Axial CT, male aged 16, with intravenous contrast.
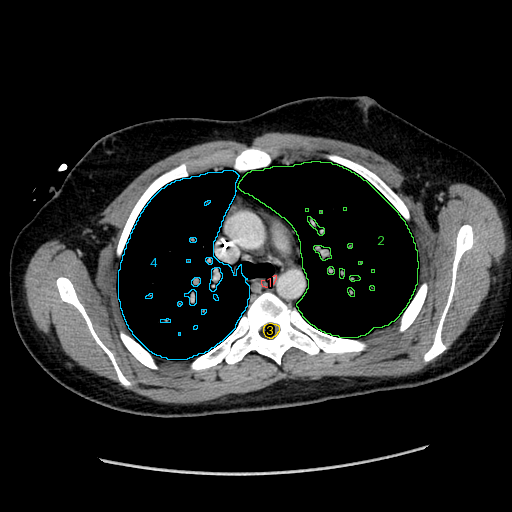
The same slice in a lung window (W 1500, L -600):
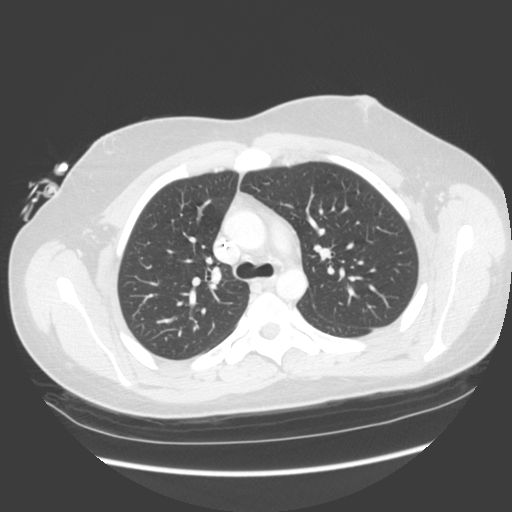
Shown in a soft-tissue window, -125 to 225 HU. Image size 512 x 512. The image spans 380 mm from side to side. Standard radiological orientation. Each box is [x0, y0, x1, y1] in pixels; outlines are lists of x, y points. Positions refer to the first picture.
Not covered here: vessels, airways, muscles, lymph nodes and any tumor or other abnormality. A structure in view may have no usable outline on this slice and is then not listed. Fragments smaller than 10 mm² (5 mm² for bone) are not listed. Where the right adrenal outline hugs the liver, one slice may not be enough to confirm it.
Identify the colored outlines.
1: esophagus
2: left lung
3: vertebral canal
4: right lung
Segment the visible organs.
- Right lung: outline 223,170 233,170 239,176 235,195 213,242 213,255 228,264 234,275 241,264 241,272 249,285 247,306 235,328 208,351 187,359 167,359 149,351 126,324 118,299 118,270 122,255 140,213 161,188 175,180 with a hole 215,267 220,269 222,277 212,291 209,284 211,270 with a hole 195,277 200,279 196,286 191,283 with a hole 192,289 196,292 193,305 184,295
- Left lung: outline 311,161 337,164 366,180 398,212 415,243 417,284 409,302 394,321 374,327 365,335 331,335 317,329 302,316 296,303 306,291 308,280 302,268 296,232 283,217 237,187 251,170 with a hole 308,216 324,229 321,235 309,223 with a hole 315,245 328,247 331,257 323,260 313,248
- Esophagus: [261, 275, 276, 287]
- Vertebral canal: [263, 323, 279, 338]
- Bone: outline 61,277 67,278 72,284 76,297 89,318 93,330 99,340 113,355 116,365 122,375 129,382 128,384 124,384 120,381 110,357 95,340 81,312 73,304 64,301 61,298 56,283 57,280; outline 182,165 185,166 185,171 187,174 168,181 152,194 137,214 123,247 121,251 118,252 118,244 126,222 140,198 156,180; outline 122,334 132,339 149,354 155,366 154,368 144,365 132,354 123,342 121,338; outline 265,293 275,296 291,313 295,311 312,328 335,338 353,340 361,346 360,349 328,353 320,348 316,354 310,354 291,346 282,354 279,363 253,349 232,364 223,357 215,365 196,369 194,362 230,336 242,318 248,316 252,304 with a hole 268,321 280,326 279,333 272,340 262,338 257,332 258,328; [236, 149, 269, 169]; outline 331,156 336,156 348,160 365,168 374,174 400,199 408,211 408,216 405,217 388,198 363,175 346,165 334,161 330,158; outline 424,285 426,287 426,294 420,310 414,320 404,330 402,330 401,326 403,315 420,288; outline 464,225 468,225 471,227 473,242 472,246 461,255 457,264 454,289 447,311 443,319 440,332 440,340 445,348 440,353 427,361 424,357 434,344 436,332 448,302 452,285 453,262 456,251 456,239 460,228
- Body surface (skin): outline 321,96 362,96 374,100 471,157 498,185 510,218 510,293 497,337 481,358 447,377 415,387 375,391 293,407 193,417 138,415 100,405 67,389 38,364 24,345 14,322 10,301 10,258 19,233 68,168 101,138 134,124 165,118 240,120 282,104